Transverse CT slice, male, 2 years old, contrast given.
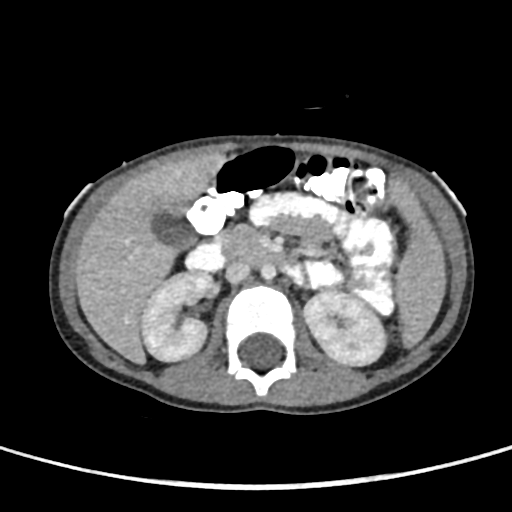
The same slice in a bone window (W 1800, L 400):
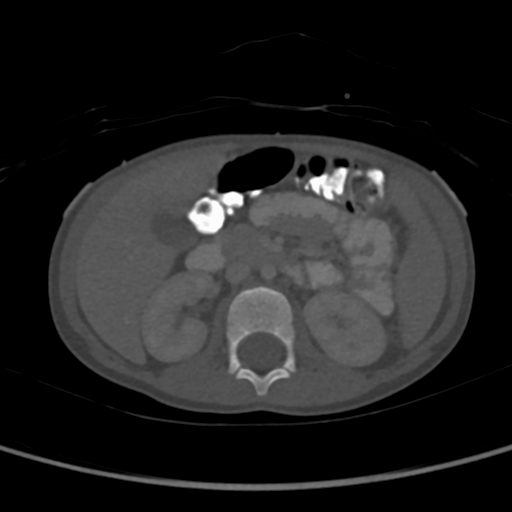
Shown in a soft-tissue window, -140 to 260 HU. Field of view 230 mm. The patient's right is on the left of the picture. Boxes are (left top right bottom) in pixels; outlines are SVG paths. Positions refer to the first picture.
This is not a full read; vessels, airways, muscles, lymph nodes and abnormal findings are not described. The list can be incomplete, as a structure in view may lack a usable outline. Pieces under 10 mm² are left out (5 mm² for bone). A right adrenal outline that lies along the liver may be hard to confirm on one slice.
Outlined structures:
[{"structure": "liver", "location": ["outline M205 153H221L225 157L204 190L184 211L159 206L150 210L145 218L151 239L176 254L139 317L138 332L145 356V362L140 364L114 349L86 317L76 284L80 244L100 208L127 181L162 164Z"]},
{"structure": "right kidney", "location": ["outline M184 272L209 273L213 279L214 289L208 295L186 299L175 318L174 328L177 330L185 318L191 317L205 325L206 336L195 353L180 360L164 361L155 357L144 343L141 331L142 316L156 289L172 276Z"]},
{"structure": "gallbladder", "location": ["outline M159 208H171L176 210L191 223L196 232V240L192 246L182 250L172 249L158 243L153 239L148 230L147 220L149 215L154 210Z"]},
{"structure": "duodenum", "location": ["outline M215 236L227 237L234 244L231 255L224 266L218 271L214 272L188 268L185 264V259L189 252L202 241Z", "(278 261 305 286)"]},
{"structure": "large intestine", "location": ["outline M262 145L291 148L299 159L311 154L334 155L349 158L363 168L378 167L385 178L389 205L378 214L357 215L289 179L246 200L217 231L199 232L187 215L190 206L206 190L224 161Z", "(390 316 401 346)"]},
{"structure": "pancreas", "location": ["outline M238 224H247L252 227L257 232L256 237L259 245L263 248L278 253L279 260L275 263L265 262L256 264L234 259L232 256L236 248V243L231 237L224 235L222 231L227 230Z"]},
{"structure": "spinal canal", "location": ["outline M260 335L272 338L279 347L278 358L272 364L264 367H257L250 364L244 358L242 353V347L244 343L249 338Z"]},
{"structure": "small intestine", "location": ["outline M275 191L313 196L355 216L379 218L388 224L395 235L398 250L393 278L394 311L391 315L378 314L364 300L348 291L317 290L309 286L303 265L305 259H325L342 270L346 269V256L336 239L319 246L302 245L297 236L250 224L248 209L252 202Z"]},
{"structure": "left kidney", "location": ["outline M334 291L359 299L379 319L385 332L386 343L381 354L373 362L349 365L336 361L313 336L304 316V308L315 295Z"]},
{"structure": "spleen", "location": ["outline M392 176L403 181L417 199L439 240L445 266V284L437 312L424 335L409 348L403 342L395 283L408 247L410 229L390 197L388 181Z"]},
{"structure": "bones", "location": ["outline M264 287L280 292L290 306L291 325L294 331L292 350L295 371L287 378L275 380L264 395H258L249 380L237 379L234 373L228 372L229 342L226 332L228 311L234 298L249 289Z with a hole M256 331L273 334L281 340L288 351L283 365L263 377L243 368L236 354L239 342Z"]},
{"structure": "skin surface", "location": ["outline M217 135L265 139L321 136L360 142L405 157L427 168L447 184L466 217L473 252L474 280L464 328L450 351L432 369L380 400L346 411L321 415L224 414L191 411L160 402L97 373L70 350L54 322L49 295L52 249L68 206L87 185L124 162L176 142Z"]}]